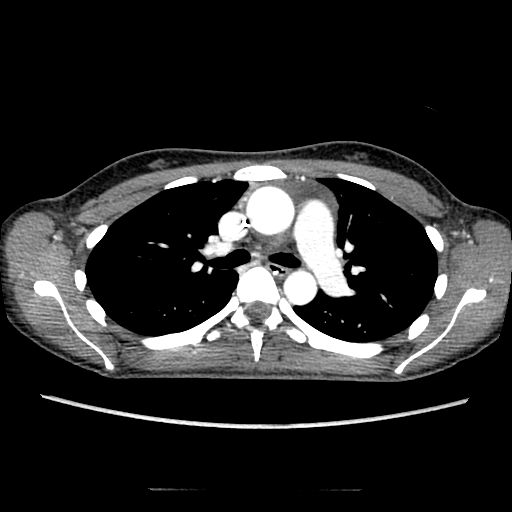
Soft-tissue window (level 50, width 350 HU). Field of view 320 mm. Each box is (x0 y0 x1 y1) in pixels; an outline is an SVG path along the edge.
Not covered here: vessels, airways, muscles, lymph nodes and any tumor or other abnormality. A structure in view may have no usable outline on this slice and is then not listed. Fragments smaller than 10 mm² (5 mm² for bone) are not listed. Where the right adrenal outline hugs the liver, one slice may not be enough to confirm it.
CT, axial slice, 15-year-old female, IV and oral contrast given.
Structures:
| Organ or tissue | Where |
|---|---|
| Right lung | outline M222 178L247 183V189L238 202L219 220L217 234L206 248L212 256H222L235 250L236 259L241 264L237 285L228 302L193 327L164 335H136L113 323L90 294L84 271L88 253L103 237L111 222L159 190L201 179Z |
| Right breast | outline M172 148H181L197 152L205 156L207 160L189 165L159 168L138 173L128 177L110 189L102 191V186L108 173L119 161L129 156L150 150Z |
| Spinal canal | (246 301 270 324) |
| Esophagus | (264 262 287 278) |
| Left lung | outline M328 180L351 182L375 192L416 221L433 247L436 273L431 294L417 316L394 333L369 338L358 322L355 329L361 330V334L355 330L351 338L336 337L295 311L298 306L310 304L319 294L332 300L354 296L357 292L350 286L349 276H358L367 270L347 256L356 247L348 237L351 213L345 225L343 243L340 245L338 242L341 206L338 194L326 182Z with a hole M380 292L393 306L391 308L379 296Z |
| Left breast | outline M349 142L368 143L393 150L401 157L407 171L405 173H400L358 161L318 158L319 155L341 144Z |
| Bones | outline M39 280H46L55 286L63 302V305L65 307L66 313L70 321L80 334L103 353L102 355L110 362L112 366L110 368L106 366L98 351L80 337H78L76 332L68 323L59 302L53 296L40 295L36 292L34 289V285Z; (74 270 85 289); outline M102 225L106 227L104 234L94 245L89 247L86 244V240L96 228Z; (86 300 104 324); outline M257 266L269 273L279 295L307 324L338 340L377 344L380 347L379 352L370 357H353L313 347L306 340L297 341L288 333L296 326L284 313L280 315L281 320L273 328L266 323L272 310L278 308L279 304L258 299L239 303L247 320L242 326L233 322V313L230 312L210 327L195 344L163 349H153L145 344L144 341L148 338L183 332L214 316L237 294L241 275Z; (168 177 194 187); (208 331 218 339); (235 166 284 180); (252 330 262 358); (341 175 372 187); outline M471 288L483 290L485 292L484 297L479 301L465 304L459 310L450 328L435 344L408 361L401 371H396V369L404 361L422 349L429 346L444 332V330L451 323V319L454 312L463 295L467 290Z; outline M423 315L427 316L428 318V322L425 328L418 335L413 338H410L409 331L411 325L419 317Z; outline M429 226L434 228L439 233L443 241V247L440 250H438L434 246L426 232V228Z; (434 275 447 297) |
| Skin surface | outline M338 140L366 142L402 154L428 170L458 198L493 210L510 222V298L497 336L476 356L433 377L392 385L297 383L275 379L117 381L53 357L24 336L10 320L1 297V223L23 205L62 194L113 162L146 150L198 148L255 152Z |